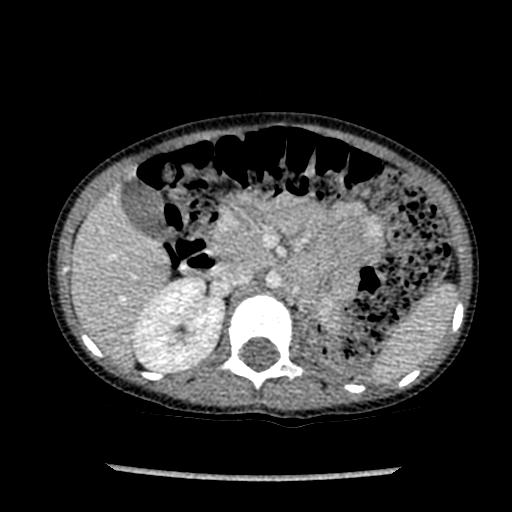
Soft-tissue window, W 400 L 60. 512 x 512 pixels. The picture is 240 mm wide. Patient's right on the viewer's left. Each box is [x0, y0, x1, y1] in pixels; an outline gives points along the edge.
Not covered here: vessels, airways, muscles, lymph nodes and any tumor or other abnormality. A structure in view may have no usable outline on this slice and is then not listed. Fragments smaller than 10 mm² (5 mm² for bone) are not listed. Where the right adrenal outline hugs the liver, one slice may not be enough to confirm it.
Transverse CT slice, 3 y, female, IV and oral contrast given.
On this slice:
Liver: outline 116,181 119,182 118,202 122,213 133,228 160,247 167,266 165,281 146,299 136,316 131,333 133,363 129,366 108,357 85,332 76,315 70,287 72,253 80,226 95,203
Gallbladder: [120, 177, 167, 239]
Right kidney: outline 185,277 201,280 207,295 223,300 224,314 219,336 209,355 194,366 175,372 153,371 136,358 134,331 138,317 160,288
Large intestine: outline 273,124 310,128 359,145 396,164 432,195 451,228 453,255 450,267 352,382 320,377 297,364 294,355 315,340 331,337 341,329 358,269 363,264 375,263 386,246 387,230 379,216 369,210 360,198 338,198 325,203 274,203 246,191 231,191 224,196 223,215 209,243 185,256 173,268 164,246 169,234 164,199 135,171 136,164 153,152 193,140 212,140 226,133 242,134
Duodenum: [180, 249, 229, 273]
Pancreas: [217, 226, 262, 262]
Small intestine: outline 236,192 275,206 359,202 383,224 385,238 381,251 374,260 361,262 355,267 343,317 334,332 313,336 305,311 288,300 282,291 282,282 275,267 290,253 291,243 287,234 279,228 255,223 226,223 226,202
Spinal canal: [239, 337, 280, 373]
Spleen: outline 442,283 450,283 455,287 455,303 451,319 438,346 409,372 385,383 370,381 370,371 380,352
Bones: [82, 335, 101, 356]; [142, 372, 161, 379]; outline 257,295 271,296 287,310 291,321 288,359 302,369 300,375 292,378 287,375 267,377 259,388 250,379 223,367 232,356 228,330 232,316 238,304 250,296 with a hole 254,336 269,338 280,352 278,361 262,372 255,372 236,355 241,345; [345, 384, 364, 393]; [399, 370, 418, 386]; [452, 304, 462, 329]
Skin surface: outline 245,113 315,115 361,126 426,159 455,189 475,235 479,264 476,304 469,331 457,355 430,385 416,395 374,411 304,419 178,411 113,387 89,369 66,341 50,302 48,252 57,218 74,188 101,162 145,138 190,122